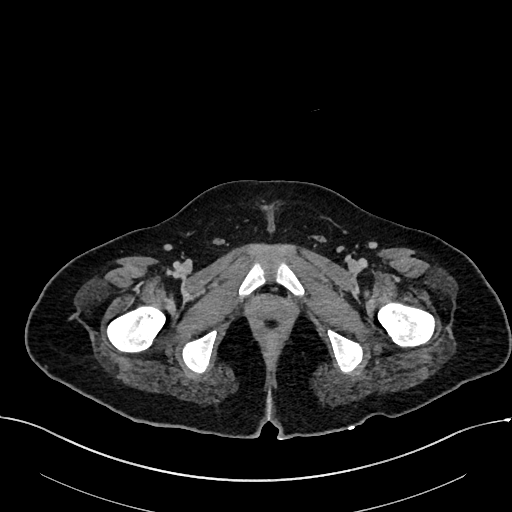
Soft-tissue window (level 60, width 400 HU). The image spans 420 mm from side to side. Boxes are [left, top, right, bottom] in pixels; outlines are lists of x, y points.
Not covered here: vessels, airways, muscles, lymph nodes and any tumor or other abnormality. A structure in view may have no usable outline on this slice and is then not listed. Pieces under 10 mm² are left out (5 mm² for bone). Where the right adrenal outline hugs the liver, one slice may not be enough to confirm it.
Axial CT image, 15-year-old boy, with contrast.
On this slice:
Prostate at [253, 293, 284, 317]. Right proximal femur: [107, 306, 165, 352]. Left proximal femur at [377, 303, 435, 347]. Other bones: outline 214,330 216,332 216,336 213,341 209,361 202,372 196,372 186,365 183,360 182,351 187,343 202,338; outline 256,264 258,264 263,271 263,283 248,294 240,294 238,291 240,286 250,270; outline 282,264 286,265 296,277 304,290 302,294 293,293 277,280 278,269; outline 328,330 331,330 344,338 355,342 361,348 361,361 350,371 346,372 340,368 334,355 332,344 327,333. The outer skin contour is at outline 237,180 293,180 316,184 336,192 375,216 426,232 456,248 485,277 510,320 510,359 496,371 464,383 408,413 394,417 376,415 343,431 287,439 270,426 252,439 233,439 137,423 53,379 32,360 24,339 28,316 48,281 65,264 119,236 158,224 199,194.